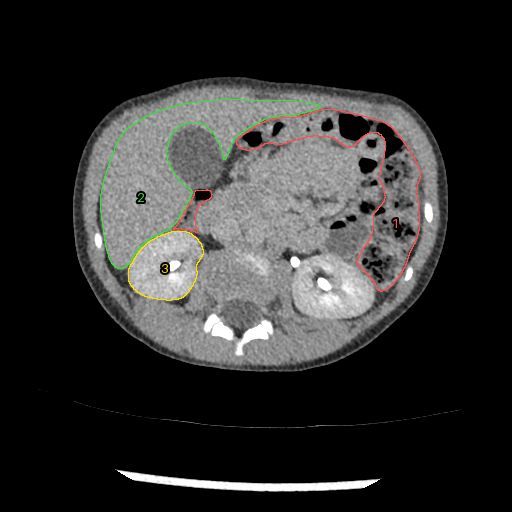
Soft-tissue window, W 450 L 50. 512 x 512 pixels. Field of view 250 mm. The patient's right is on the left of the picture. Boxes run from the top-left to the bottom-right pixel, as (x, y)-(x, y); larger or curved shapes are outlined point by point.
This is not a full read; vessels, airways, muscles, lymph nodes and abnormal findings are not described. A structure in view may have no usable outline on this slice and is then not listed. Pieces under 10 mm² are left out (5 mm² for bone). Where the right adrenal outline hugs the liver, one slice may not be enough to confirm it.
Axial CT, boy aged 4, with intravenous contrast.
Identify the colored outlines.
1: large intestine
2: liver
3: right kidney
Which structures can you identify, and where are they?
- Spinal canal: outline (231, 300) (244, 300) (255, 304) (259, 309) (260, 314) (258, 322) (255, 325) (248, 328) (239, 328) (228, 323) (223, 318) (221, 310) (222, 306)
- Liver: outline (216, 99) (295, 100) (320, 107) (295, 115) (269, 117) (254, 124) (234, 138) (225, 159) (215, 136) (207, 127) (198, 122) (179, 126) (169, 138) (166, 155) (178, 179) (191, 189) (191, 196) (169, 229) (147, 240) (125, 267) (115, 267) (105, 246) (100, 194) (118, 138) (133, 123) (158, 110); 30.5 cm²
- Gallbladder: outline (192, 124) (202, 126) (210, 133) (220, 153) (221, 173) (218, 181) (210, 187) (193, 188) (189, 186) (179, 177) (170, 163) (169, 146) (173, 135) (181, 127); 6.4 cm²
- Pancreas: (224, 181)-(249, 193)
- Duodenum: outline (217, 190) (227, 195) (247, 194) (277, 224) (282, 230) (286, 241) (285, 249) (278, 257) (273, 256) (268, 251) (266, 231) (263, 227) (259, 225) (243, 227) (233, 216) (216, 217) (208, 232) (202, 233) (199, 231) (197, 225) (198, 211) (202, 205) (214, 197) (214, 193); 5.7 cm²
- Small intestine: outline (370, 133) (377, 134) (383, 142) (377, 175) (383, 197) (371, 212) (371, 231) (357, 255) (351, 259) (323, 249) (305, 253) (292, 250) (282, 227) (249, 193) (250, 183) (244, 163) (251, 161) (267, 145) (280, 146) (321, 137) (333, 139) (345, 148) (353, 148); 30.2 cm²
- Large intestine: outline (206, 189) (210, 190) (212, 194) (211, 197) (201, 203) (196, 210) (195, 225) (197, 232) (189, 229) (173, 229) (180, 220) (184, 210) (192, 199) (194, 191); outline (321, 109) (350, 112) (389, 124) (419, 167) (417, 238) (401, 274) (382, 291) (356, 263) (371, 235) (373, 213) (385, 196) (379, 179) (385, 149) (381, 135) (370, 132) (350, 147) (332, 137) (317, 135) (282, 144) (269, 142) (250, 150) (236, 144) (239, 136) (266, 120) (296, 117); 24.6 cm²
- Right kidney: outline (171, 231) (189, 232) (201, 243) (203, 254) (196, 265) (195, 281) (189, 291) (178, 299) (166, 300) (144, 296) (130, 285) (128, 268) (138, 251) (147, 242); 9.5 cm²
- Left kidney: outline (320, 254) (331, 254) (347, 260) (370, 280) (374, 287) (374, 299) (365, 312) (350, 318) (326, 319) (306, 315) (296, 307) (291, 291) (295, 270) (303, 260); 10.4 cm²
- Bones: (94, 234)-(101, 247); outline (212, 314) (215, 314) (220, 321) (232, 331) (231, 339) (228, 340) (221, 336) (214, 336) (211, 334) (210, 330) (207, 332) (204, 330) (204, 324) (209, 316); outline (263, 320) (269, 322) (272, 328) (272, 332) (268, 334) (267, 339) (252, 339) (242, 345) (242, 353) (240, 355) (236, 354) (237, 344) (243, 338) (246, 331) (256, 326); (247, 255)-(254, 261); (256, 262)-(265, 272); (404, 267)-(412, 280); (424, 203)-(432, 222)
- Skin surface: outline (216, 76) (300, 82) (388, 94) (411, 106) (435, 138) (445, 168) (448, 199) (445, 236) (435, 269) (421, 294) (402, 315) (368, 344) (337, 361) (294, 371) (245, 371) (174, 359) (124, 330) (98, 301) (82, 271) (74, 239) (73, 195) (79, 162) (96, 126) (113, 108) (130, 98) (188, 80)